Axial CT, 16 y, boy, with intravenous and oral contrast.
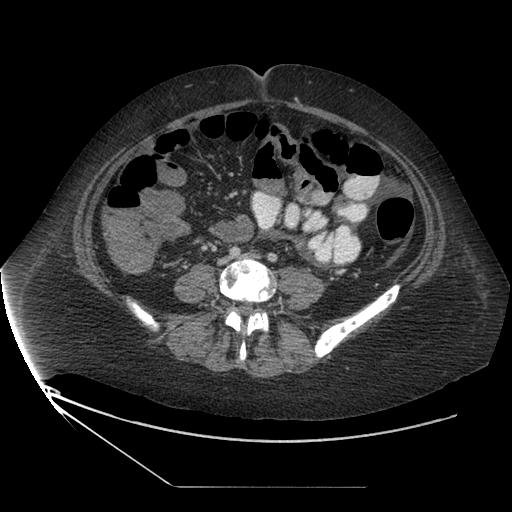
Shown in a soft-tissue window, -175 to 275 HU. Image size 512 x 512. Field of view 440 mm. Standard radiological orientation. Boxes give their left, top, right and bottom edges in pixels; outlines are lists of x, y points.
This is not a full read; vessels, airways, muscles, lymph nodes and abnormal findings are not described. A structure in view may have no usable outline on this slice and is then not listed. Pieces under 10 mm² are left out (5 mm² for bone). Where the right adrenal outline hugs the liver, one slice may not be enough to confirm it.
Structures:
Small intestine: outline (238, 109) (250, 109) (279, 122) (294, 137) (308, 133) (317, 156) (335, 168) (342, 169) (346, 165) (351, 144) (356, 139) (379, 151) (384, 168) (376, 190) (366, 202) (368, 212) (357, 226) (361, 247) (352, 262) (338, 267) (320, 267) (307, 258) (296, 238) (279, 232) (264, 234) (257, 228) (250, 211) (250, 168) (259, 145) (253, 136) (242, 142) (231, 142) (225, 136) (210, 140) (198, 134) (185, 147) (172, 152) (171, 158) (187, 177) (177, 190) (184, 200) (182, 217) (191, 231) (168, 243) (160, 243) (146, 233) (144, 197) (159, 184) (161, 177) (153, 153) (157, 135) (177, 126) (190, 129) (205, 116); left=208, top=214, right=253, bottom=242. The large intestine is at outline (141, 154) (151, 156) (157, 167) (156, 184) (140, 193) (141, 227) (144, 235) (156, 246) (156, 258) (147, 270) (131, 274) (116, 266) (108, 255) (100, 203) (110, 185) (116, 181) (124, 164); left=313, top=127, right=348, bottom=167; left=374, top=175, right=415, bottom=247. Skeleton at outline (133, 303) (138, 305) (152, 317) (153, 321) (156, 324) (155, 327) (151, 324) (145, 323) (136, 315) (131, 305); left=220, top=257, right=277, bottom=301; left=225, top=310, right=241, bottom=331; left=239, top=342, right=246, bottom=360; left=245, top=312, right=268, bottom=334; outline (395, 285) (399, 286) (399, 288) (395, 299) (391, 303) (360, 326) (352, 330) (329, 352) (321, 357) (316, 354) (314, 350) (316, 343) (326, 330) (338, 323) (341, 323) (345, 319) (354, 316). Outer skin contour: outline (222, 64) (238, 64) (257, 72) (279, 64) (302, 64) (342, 74) (387, 98) (425, 133) (451, 171) (509, 282) (509, 295) (499, 333) (489, 359) (481, 369) (411, 403) (362, 417) (321, 423) (261, 418) (251, 421) (182, 411) (77, 375) (36, 380) (16, 342) (2, 301) (1, 264) (32, 227) (82, 149) (122, 107) (165, 80).